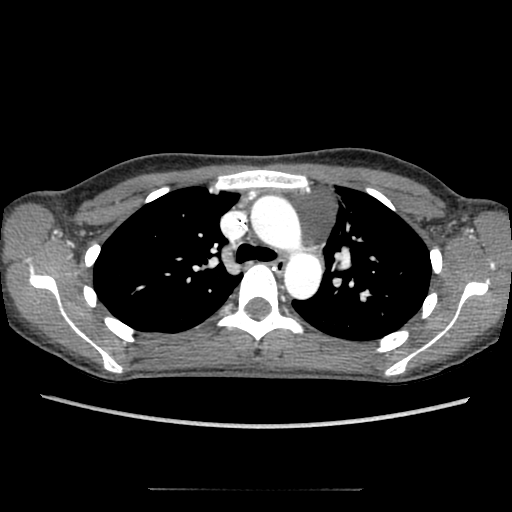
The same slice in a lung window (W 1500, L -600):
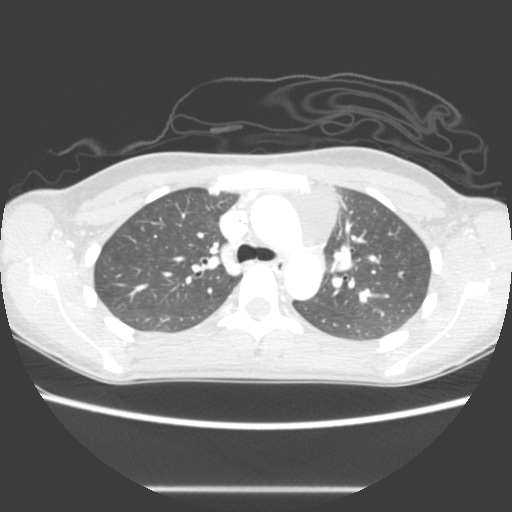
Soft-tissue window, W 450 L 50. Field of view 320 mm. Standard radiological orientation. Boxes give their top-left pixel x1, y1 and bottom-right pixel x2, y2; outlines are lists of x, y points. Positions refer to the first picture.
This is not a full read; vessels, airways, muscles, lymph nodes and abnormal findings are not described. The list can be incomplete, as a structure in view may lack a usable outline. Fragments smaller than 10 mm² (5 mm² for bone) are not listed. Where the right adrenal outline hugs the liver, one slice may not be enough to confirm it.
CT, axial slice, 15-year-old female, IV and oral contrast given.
On this slice:
[{"structure": "right lung", "location": ["outline [195, 183, 205, 184, 213, 191, 239, 194, 236, 204, 221, 218, 220, 228, 227, 239, 221, 247, 221, 256, 240, 282, 215, 315, 189, 331, 171, 335, 138, 332, 100, 304, 91, 282, 92, 266, 108, 233, 127, 215, 178, 186]"]},
{"structure": "spinal canal", "location": ["x1=246 y1=297 x2=270 y2=320"]},
{"structure": "esophagus", "location": ["x1=270 y1=259 x2=285 y2=277"]},
{"structure": "left lung", "location": ["outline [342, 188, 366, 194, 389, 209, 417, 235, 429, 255, 429, 282, 418, 309, 397, 328, 371, 339, 327, 333, 307, 321, 293, 305, 295, 300, 312, 298, 327, 272, 333, 275, 331, 284, 336, 294, 343, 279, 335, 273, 348, 270, 353, 265, 350, 246, 346, 243, 333, 252, 329, 264, 324, 252, 341, 209, 346, 207, 340, 193] with a hole [366, 287, 374, 295, 362, 303, 357, 294]"]},
{"structure": "bones", "location": ["outline [32, 271, 36, 275, 50, 276, 55, 281, 61, 306, 64, 309, 68, 319, 84, 336, 103, 350, 121, 368, 119, 371, 111, 371, 104, 366, 104, 362, 100, 352, 86, 339, 78, 334, 62, 315, 58, 305, 58, 301, 51, 291, 45, 288, 35, 287, 31, 284, 30, 275]", "x1=84 y1=286 x2=95 y2=306", "x1=85 y1=245 x2=99 y2=265", "outline [106, 318, 113, 318, 128, 326, 132, 331, 132, 340, 126, 341, 115, 334, 107, 326, 105, 322]", "x1=147 y1=188 x2=167 y2=201", "x1=216 y1=170 x2=307 y2=189", "outline [259, 264, 265, 266, 273, 276, 277, 289, 277, 308, 279, 313, 284, 317, 294, 320, 300, 326, 300, 331, 294, 332, 289, 329, 276, 328, 257, 339, 242, 329, 219, 323, 223, 318, 234, 314, 238, 310, 240, 286, 244, 275, 250, 268] with a hole [256, 296, 264, 298, 271, 306, 271, 311, 260, 321, 253, 320, 244, 311, 244, 306]", "x1=367 y1=188 x2=393 y2=207", "x1=379 y1=331 x2=407 y2=351", "outline [470, 282, 487, 282, 487, 290, 480, 295, 471, 295, 463, 302, 459, 309, 459, 316, 456, 322, 444, 334, 432, 342, 427, 348, 428, 350, 420, 352, 413, 358, 410, 358, 407, 361, 403, 371, 400, 373, 388, 374, 386, 372, 391, 366, 400, 360, 406, 358, 414, 350, 422, 347, 425, 344, 428, 344, 449, 324, 449, 321, 458, 308, 464, 289]", "x1=422 y1=294 x2=437 y2=317", "x1=430 y1=249 x2=441 y2=272"]},
{"structure": "skin surface", "location": ["outline [330, 148, 363, 148, 389, 154, 422, 168, 459, 194, 491, 200, 509, 213, 510, 298, 497, 336, 487, 348, 437, 375, 400, 385, 258, 377, 177, 379, 168, 376, 115, 383, 86, 375, 57, 357, 40, 351, 23, 339, 10, 323, 1, 298, 1, 215, 17, 198, 36, 191, 67, 188, 116, 164, 149, 154, 183, 152, 259, 156]"]}]